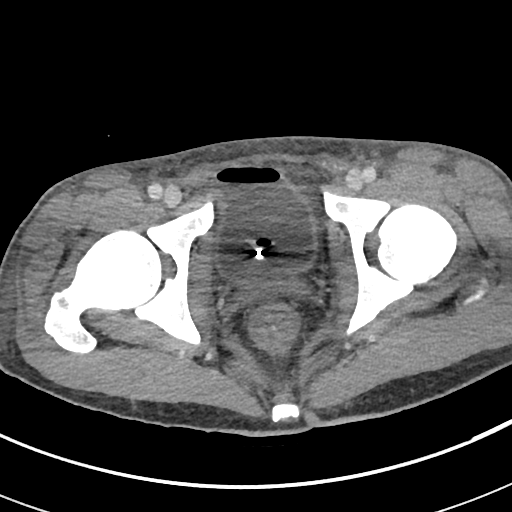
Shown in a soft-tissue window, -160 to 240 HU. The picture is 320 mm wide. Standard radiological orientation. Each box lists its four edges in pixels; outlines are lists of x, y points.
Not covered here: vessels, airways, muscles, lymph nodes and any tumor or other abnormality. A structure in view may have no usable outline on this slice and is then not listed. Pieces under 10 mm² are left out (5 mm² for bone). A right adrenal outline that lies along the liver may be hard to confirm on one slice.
Axial CT, 16-year-old male, contrast given.
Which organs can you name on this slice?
Head of the right femur, bladder, rectum and head of the left femur.
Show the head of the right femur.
Outline (115, 231) (139, 234) (153, 246) (160, 268) (157, 289) (147, 301) (126, 309) (86, 306) (77, 320) (95, 339) (95, 345) (89, 351) (67, 349) (45, 326) (52, 298) (72, 285) (78, 264) (94, 244).
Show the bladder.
Outline (258, 164) (278, 167) (306, 203) (313, 222) (315, 250) (311, 261) (292, 274) (262, 283) (236, 283) (225, 278) (217, 266) (220, 210) (213, 175) (227, 166).
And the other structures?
Rectum: left=247, top=302, right=300, bottom=355
Head of the left femur: outline (407, 206) (421, 206) (435, 212) (455, 235) (455, 247) (448, 261) (433, 277) (419, 284) (411, 284) (394, 277) (378, 257) (381, 245) (380, 228) (383, 222) (393, 211); outline (482, 278) (486, 279) (489, 284) (486, 293) (479, 299) (464, 304) (463, 302) (478, 290) (479, 282)
Remaining bones: outline (208, 202) (212, 204) (212, 223) (204, 234) (197, 235) (192, 240) (189, 247) (186, 297) (190, 317) (200, 337) (199, 342) (194, 344) (173, 336) (152, 321) (139, 318) (135, 310) (155, 297) (164, 288) (166, 280) (173, 279) (177, 273) (175, 260) (149, 237) (147, 230) (197, 210); left=272, top=404, right=298, bottom=421; outline (326, 191) (343, 197) (373, 199) (389, 204) (389, 209) (373, 229) (365, 233) (363, 255) (370, 267) (412, 286) (409, 293) (389, 303) (373, 319) (350, 333) (347, 330) (358, 295) (357, 270) (346, 225) (333, 220) (326, 212) (324, 201)
Body surface (skin): outline (271, 136) (433, 142) (478, 154) (508, 174) (511, 179) (510, 367) (455, 393) (387, 417) (295, 435) (261, 438) (161, 427) (122, 419) (73, 405) (1, 372) (1, 254) (21, 222) (48, 189) (74, 174) (105, 164) (160, 156) (218, 142)